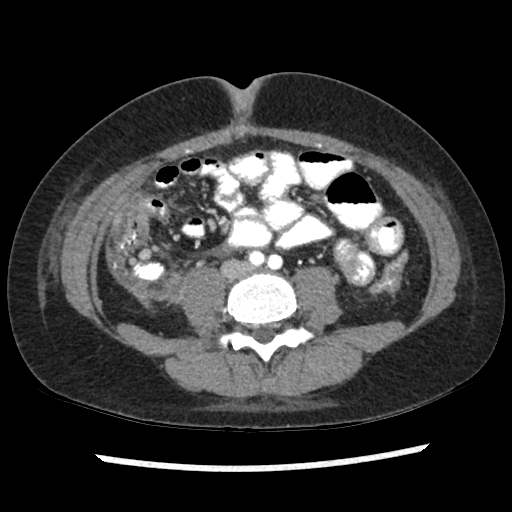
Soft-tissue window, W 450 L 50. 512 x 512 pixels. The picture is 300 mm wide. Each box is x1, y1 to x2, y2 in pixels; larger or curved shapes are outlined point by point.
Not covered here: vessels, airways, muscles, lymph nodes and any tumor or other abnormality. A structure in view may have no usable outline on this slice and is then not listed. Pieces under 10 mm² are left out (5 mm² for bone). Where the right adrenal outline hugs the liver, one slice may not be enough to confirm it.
CT, axial slice, 10 y, boy, IV contrast given.
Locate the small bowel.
At x1=131 y1=261 x2=165 y2=283; x1=134 y1=194 x2=169 y2=225; outline [252, 148, 282, 149, 294, 155, 300, 150, 315, 148, 338, 152, 352, 159, 357, 171, 377, 194, 384, 214, 394, 216, 402, 223, 405, 238, 401, 248, 391, 256, 372, 251, 370, 253, 377, 267, 372, 281, 363, 287, 349, 285, 332, 255, 332, 246, 339, 236, 347, 236, 360, 244, 365, 240, 363, 235, 346, 228, 332, 215, 322, 200, 321, 191, 293, 185, 288, 191, 289, 198, 305, 211, 277, 233, 268, 247, 228, 255, 219, 246, 228, 234, 231, 218, 213, 199, 216, 186, 213, 178, 181, 173, 167, 187, 158, 188, 153, 183, 155, 170, 163, 164, 196, 155, 227, 159]; x1=181 y1=215 x2=204 y2=239.
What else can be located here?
Large bowel: x1=108 y1=210 x2=149 y2=278; outline [307, 212, 312, 212, 322, 218, 331, 226, 336, 235, 288, 251, 278, 251, 275, 249, 273, 243, 277, 236, 299, 220]; outline [404, 248, 407, 248, 408, 250, 408, 259, 401, 274, 400, 288, 396, 296, 391, 298, 384, 294, 367, 295, 364, 292, 380, 275, 383, 263, 386, 260, 395, 258]
Bone: outline [301, 328, 310, 333, 311, 336, 303, 342, 301, 341, 294, 347, 285, 344, 280, 345, 274, 350, 267, 360, 264, 360, 253, 348, 249, 346, 242, 346, 236, 350, 233, 348, 232, 343, 229, 339, 225, 344, 223, 344, 220, 340, 223, 336, 238, 332, 242, 335, 252, 337, 258, 343, 266, 344, 269, 343, 278, 334, 282, 334, 289, 329, 299, 330]; outline [254, 274, 274, 275, 286, 281, 293, 290, 296, 304, 295, 310, 284, 318, 256, 324, 239, 321, 231, 315, 227, 310, 227, 306, 232, 288]
Body surface (skin): outline [278, 72, 318, 74, 379, 97, 422, 127, 463, 172, 493, 230, 505, 286, 501, 325, 484, 364, 453, 391, 415, 409, 366, 423, 295, 431, 186, 429, 131, 421, 89, 409, 48, 389, 32, 373, 20, 353, 12, 331, 6, 295, 14, 235, 40, 181, 91, 127, 125, 103, 154, 88, 199, 76, 241, 85]